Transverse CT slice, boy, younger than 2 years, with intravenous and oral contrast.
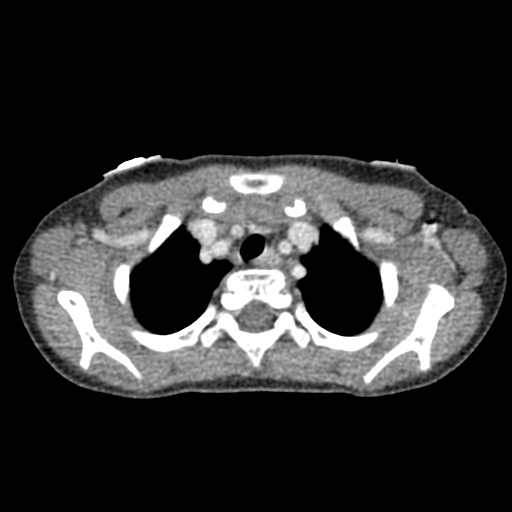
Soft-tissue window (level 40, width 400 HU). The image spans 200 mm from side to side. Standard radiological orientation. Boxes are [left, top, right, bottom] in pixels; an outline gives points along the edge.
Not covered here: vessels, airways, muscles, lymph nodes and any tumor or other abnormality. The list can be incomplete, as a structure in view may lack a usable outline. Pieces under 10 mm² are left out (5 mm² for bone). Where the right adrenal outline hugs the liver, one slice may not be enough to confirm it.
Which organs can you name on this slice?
Spinal canal, right lung, left lung and esophagus.
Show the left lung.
Outline 325,227 370,263 379,276 381,299 376,312 363,329 349,335 330,331 314,320 299,287 300,281 308,273 302,258 320,243.
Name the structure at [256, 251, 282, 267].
Esophagus.
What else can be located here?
- Spinal canal: [234, 300, 277, 333]
- Right lung: outline 179,228 183,228 199,246 197,256 202,264 225,261 230,267 196,319 176,331 157,333 142,324 136,316 130,276
- Skeleton: outline 63,290 77,292 83,298 88,308 94,329 101,338 127,357 138,372 139,377 124,364 102,351 96,351 92,354 86,368 80,364 83,349 80,334 71,316 57,298 58,294; [114, 265, 129, 302]; outline 210,307 214,309 214,316 201,329 197,336 197,339 191,345 185,345 169,351 158,351 139,342 132,334 132,332 134,331 161,336 174,334 191,325; [149, 215, 179, 250]; outline 299,306 318,326 332,334 357,337 376,332 377,335 363,347 347,351 319,345 310,334 307,343 302,347 291,331 285,329 263,351 257,365 254,365 247,352 223,328 217,330 218,335 208,346 202,342 201,336 217,324 218,316 222,313 228,313 240,331 260,333 273,329 280,315 287,312 291,315 294,325 308,335 308,329 296,316 296,310; [202, 197, 225, 213]; [221, 270, 290, 309]; [230, 174, 282, 193]; [287, 202, 303, 215]; [334, 217, 357, 245]; outline 431,284 441,286 445,289 453,298 453,306 437,322 437,327 429,348 429,366 422,369 418,354 413,350 409,350 390,360 366,382 364,376 413,330 422,305 430,291; [381, 262, 397, 306]
- Outer skin contour: outline 219,153 334,154 398,162 421,173 459,200 481,221 510,263 510,289 485,336 462,363 440,379 416,389 373,397 332,393 235,392 126,398 87,389 62,376 36,348 16,301 15,266 32,231 56,206 125,162 151,156